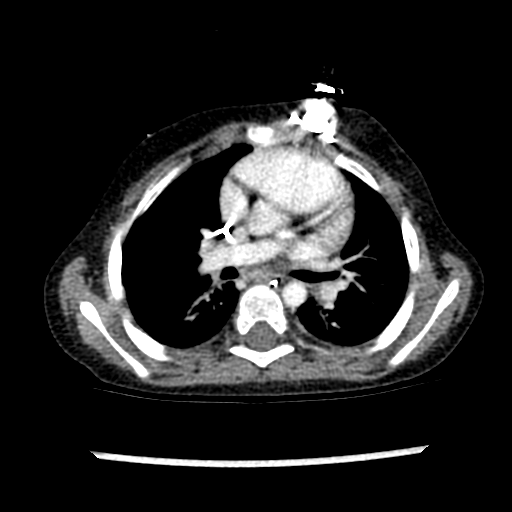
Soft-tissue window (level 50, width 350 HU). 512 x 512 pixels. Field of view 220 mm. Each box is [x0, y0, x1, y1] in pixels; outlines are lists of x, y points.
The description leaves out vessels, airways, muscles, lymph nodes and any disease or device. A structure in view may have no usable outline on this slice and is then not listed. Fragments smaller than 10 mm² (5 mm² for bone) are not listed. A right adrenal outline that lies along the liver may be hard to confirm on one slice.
Axial CT, 2-year-old boy, contrast-enhanced.
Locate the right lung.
Outline 235,145 243,145 247,150 230,165 219,183 218,223 198,229 199,242 191,253 198,260 196,279 204,284 191,307 212,302 228,284 237,293 235,304 219,329 197,343 185,346 164,343 137,321 130,306 122,275 126,240 135,223 170,185 195,165.
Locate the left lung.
Outline 352,288 366,296 369,302 379,311 377,319 382,322 382,327 366,339 355,343 343,343 337,337 319,333 311,329 300,317 299,310 303,306 309,306 314,310 319,322 327,333 331,329 340,331 343,327 335,319 331,318 331,315 336,310 339,297 344,293 350,292; outline 359,184 365,185 383,201 401,235 407,278 401,300 390,316 383,314 363,283 369,280 367,277 359,268 353,269 349,266 358,260 381,261 375,255 366,253 372,246 369,236 356,252 346,252 356,230 356,187.
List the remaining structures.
Heart: outline 278,146 298,148 319,157 346,181 353,202 352,222 345,242 334,253 302,261 269,259 248,251 227,228 220,205 226,176 249,154
Spinal canal: outline 256,324 265,324 269,326 275,333 275,341 269,347 260,349 252,345 248,340 248,333
Esophagus: [267, 272, 284, 292]
Skeleton: outline 85,301 89,302 95,308 108,335 125,352 143,366 147,372 146,375 139,375 126,359 111,344 102,332 81,312 80,304 81,302; outline 119,231 121,231 119,237 119,246 121,250 121,296 118,299 116,299 112,295 109,285 108,261 112,243; outline 125,319 135,328 161,345 163,348 162,353 166,357 166,359 156,359 143,352 128,335 124,326; outline 175,169 177,169 175,174 161,189 158,195 144,209 142,208 133,218 134,212 147,191 150,190; outline 283,345 289,345 293,349 290,352 272,360 264,366 260,366 253,361 230,351 230,349 233,347 241,346 257,352 266,352; outline 261,285 266,286 273,291 281,302 282,314 285,320 285,328 281,333 279,333 265,319 256,320 245,333 241,333 238,329 237,319 240,315 240,302 242,297 251,288; [248, 126, 272, 143]; outline 339,155 360,165 373,178 378,188 374,188 350,170 337,164 335,162 335,159; outline 411,293 413,301 412,309 405,325 398,335 389,344 385,347 372,350 378,343 378,339 382,333 395,317; outline 454,280 456,280 458,284 458,290 455,296 437,315 426,332 404,358 395,364 392,363 391,360 397,353 414,339 425,327 430,320 439,300 448,286; outline 404,217 414,230 417,238 419,266 414,271 411,268 408,259 402,233 402,221
Outer skin contour: outline 320,89 330,91 343,102 369,114 394,137 420,170 444,220 479,266 483,280 481,302 469,328 451,353 430,371 400,383 352,392 281,397 198,397 134,391 102,381 69,356 49,327 44,308 44,285 53,263 87,220 126,155 151,133 196,112 221,106 291,100